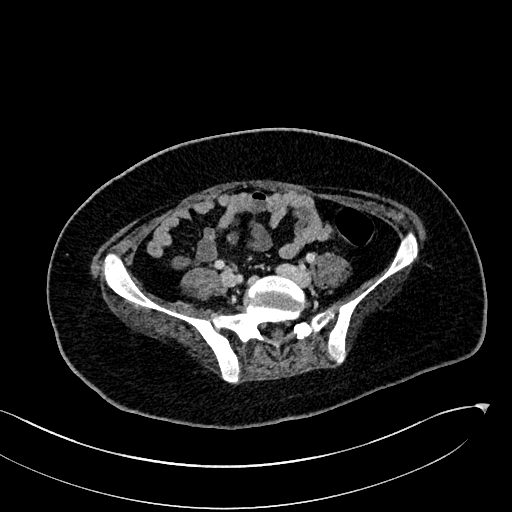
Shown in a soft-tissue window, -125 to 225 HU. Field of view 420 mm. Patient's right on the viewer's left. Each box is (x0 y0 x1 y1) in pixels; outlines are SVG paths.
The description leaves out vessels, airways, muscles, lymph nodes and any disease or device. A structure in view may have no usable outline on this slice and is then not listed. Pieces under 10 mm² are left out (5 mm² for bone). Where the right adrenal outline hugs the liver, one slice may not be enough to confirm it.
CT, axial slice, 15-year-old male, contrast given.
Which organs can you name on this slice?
Small intestine and large intestine.
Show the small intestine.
Outline M252 190L262 191L268 196L292 191L307 194L316 203L318 216L334 228L335 235L311 241L294 259L283 258L274 249L292 238L293 224L297 219L287 213L273 227L270 223L273 213H259L254 216L272 233L273 243L269 250L250 251L239 245L228 247L223 241L222 230L214 236L217 252L214 260L173 268L171 260L174 257L196 254V242L202 237V230L214 226L226 208L217 205L202 214L179 217L177 225L169 229L172 245L165 249L162 258L148 252L155 227L178 208L226 193L249 194Z.
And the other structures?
- Large intestine: (332 206 375 247)
- Skeleton: outline M109 255L115 256L121 262L135 286L151 302L177 314L207 320L213 329L227 340L235 355L237 360V379L229 381L224 378L213 349L194 325L164 311L133 302L117 293L106 279V258Z; outline M250 305L254 307L274 308L283 311L298 312V314L294 318L260 322L256 327L262 339L251 337L245 341H243L233 329L225 326L217 327L214 323V319H217L221 316H235L238 314L246 313V310Z; outline M276 276L292 281L301 290L303 294V301H298L286 292L277 291L273 289L269 291H257L253 297H250L248 291L258 280Z; outline M328 309H330L333 312V319L327 321L318 330H314L312 328L306 336L300 339L297 336V334L294 332V327L297 324L304 322L311 327L313 319L320 312H323Z; outline M410 235L415 239L416 243L415 256L408 264L391 273L377 283L355 305L349 317V322L345 333L343 358L339 361L331 356L328 351L330 334L338 320L339 309L365 292L384 275L394 261L402 242Z
- Outer skin contour: outline M257 128H301L358 140L402 158L441 188L459 211L471 234L485 281V334L472 355L317 415L244 429L192 427L125 411L101 397L72 371L58 347L46 296L52 252L69 218L100 186L157 152L199 138Z